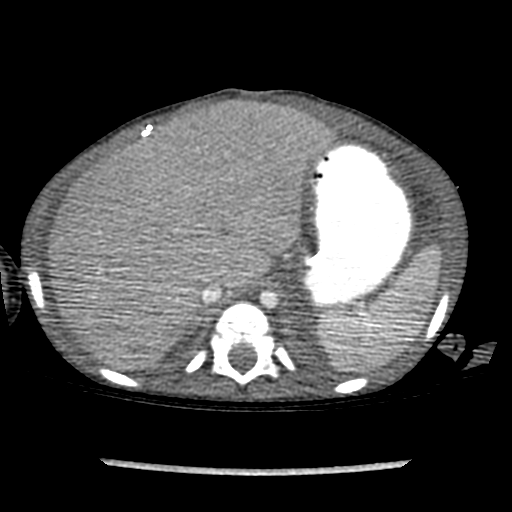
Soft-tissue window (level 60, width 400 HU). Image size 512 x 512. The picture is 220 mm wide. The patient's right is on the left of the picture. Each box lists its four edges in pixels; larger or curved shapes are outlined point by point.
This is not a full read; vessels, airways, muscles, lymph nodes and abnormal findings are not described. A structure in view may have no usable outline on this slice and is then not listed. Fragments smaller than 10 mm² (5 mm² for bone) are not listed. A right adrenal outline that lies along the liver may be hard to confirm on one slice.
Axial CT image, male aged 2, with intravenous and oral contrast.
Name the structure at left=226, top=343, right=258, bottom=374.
Spinal canal.
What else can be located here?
- Liver: outline (226, 99) (255, 99) (288, 106) (314, 117) (336, 133) (337, 139) (318, 153) (307, 172) (300, 233) (256, 281) (241, 288) (213, 283) (204, 285) (199, 290) (198, 310) (191, 323) (175, 346) (155, 363) (127, 372) (97, 363) (68, 333) (52, 292) (48, 244) (62, 199) (74, 180) (103, 157) (145, 137) (171, 118)
- Stomach: outline (344, 139) (360, 140) (376, 148) (390, 162) (411, 196) (415, 229) (404, 257) (381, 287) (355, 303) (317, 308) (311, 303) (307, 290) (297, 282) (297, 263) (315, 244) (309, 205) (309, 175) (317, 156) (328, 146)
- Spleen: outline (430, 243) (441, 246) (441, 270) (433, 306) (415, 340) (398, 358) (375, 371) (358, 375) (337, 371) (318, 342) (315, 331) (318, 316) (336, 307) (362, 312) (402, 273) (413, 255)
- Bones: left=28, top=272, right=43, bottom=307; left=101, top=369, right=136, bottom=385; left=186, top=352, right=204, bottom=372; outline (239, 303) (256, 307) (266, 318) (268, 329) (264, 335) (271, 337) (274, 345) (269, 356) (276, 368) (275, 376) (262, 373) (245, 383) (240, 383) (213, 369) (214, 350) (211, 342) (215, 335) (221, 336) (216, 325) (228, 308) with a hole (244, 342) (254, 347) (258, 358) (255, 365) (242, 375) (228, 362) (227, 354) (233, 346); left=275, top=347, right=293, bottom=369; left=336, top=378, right=366, bottom=392; left=427, top=295, right=447, bottom=337
- Skin surface: outline (234, 88) (305, 92) (372, 116) (424, 150) (447, 173) (457, 189) (467, 222) (467, 263) (453, 316) (426, 357) (400, 381) (378, 395) (357, 400) (174, 400) (152, 393) (112, 389) (84, 380) (64, 360) (38, 324) (25, 296) (17, 316) (13, 321) (9, 320) (0, 271) (1, 259) (10, 258) (16, 264) (20, 262) (24, 222) (44, 185) (79, 152) (121, 124) (169, 104)